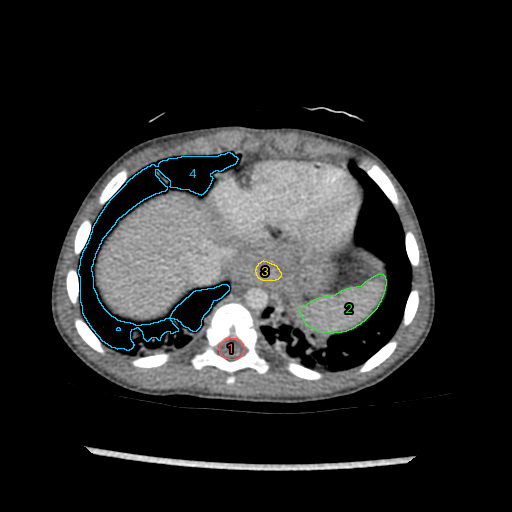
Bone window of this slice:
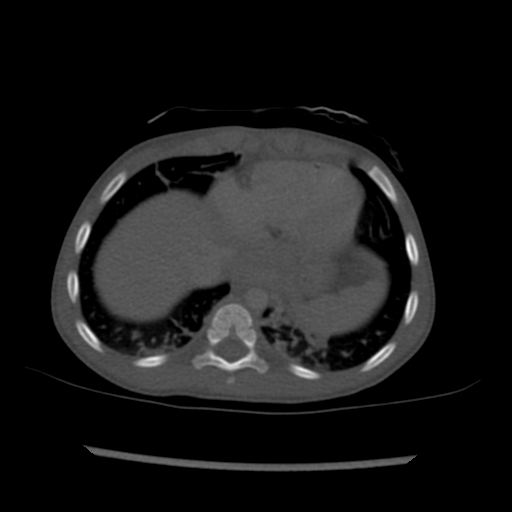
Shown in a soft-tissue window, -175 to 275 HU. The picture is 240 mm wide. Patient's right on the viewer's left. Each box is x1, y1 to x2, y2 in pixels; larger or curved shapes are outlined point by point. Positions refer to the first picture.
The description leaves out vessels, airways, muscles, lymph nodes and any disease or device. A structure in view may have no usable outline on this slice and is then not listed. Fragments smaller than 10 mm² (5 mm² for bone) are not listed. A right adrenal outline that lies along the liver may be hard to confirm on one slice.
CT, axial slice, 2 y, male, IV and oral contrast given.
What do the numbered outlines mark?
1: spinal canal
2: spleen
3: esophagus
4: right lung
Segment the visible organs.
Right lung at outline [227, 152, 238, 158, 236, 163, 211, 173, 211, 183, 201, 195, 188, 189, 170, 187, 170, 181, 156, 169, 155, 174, 167, 189, 144, 199, 116, 221, 102, 239, 91, 270, 93, 287, 103, 307, 118, 320, 136, 325, 168, 318, 175, 307, 195, 290, 221, 284, 227, 284, 229, 290, 213, 301, 196, 331, 171, 318, 178, 331, 167, 331, 160, 340, 152, 337, 146, 341, 137, 327, 130, 332, 134, 344, 131, 349, 111, 347, 91, 328, 80, 302, 80, 258, 98, 216, 130, 178, 151, 164, 157, 166, 168, 158, 217, 156]. The liver is at outline [170, 191, 203, 199, 221, 231, 254, 250, 229, 263, 217, 282, 190, 289, 163, 315, 148, 320, 126, 319, 106, 306, 96, 287, 96, 258, 108, 235, 128, 213]. Heart: outline [263, 160, 316, 160, 340, 165, 349, 171, 361, 200, 349, 238, 342, 247, 332, 252, 319, 252, 297, 245, 246, 242, 230, 236, 221, 228, 209, 205, 213, 186, 227, 172]. The spinal canal is at outline [226, 338, 237, 338, 243, 344, 244, 352, 240, 357, 236, 359, 228, 359, 223, 357, 219, 353, 219, 345]. Esophagus at x1=255 y1=260 x2=281 y2=280. The spleen is at outline [377, 274, 383, 274, 386, 279, 383, 296, 377, 308, 360, 324, 346, 331, 330, 333, 313, 329, 304, 322, 298, 310, 299, 306, 302, 307, 319, 297, 334, 295, 346, 288, 360, 286]. Left lung: outline [353, 167, 366, 174, 395, 211, 403, 232, 403, 247, 411, 276, 403, 312, 391, 336, 360, 363, 333, 369, 326, 360, 330, 349, 329, 340, 364, 327, 384, 305, 390, 290, 388, 264, 357, 238, 362, 232, 359, 221, 366, 190, 351, 171]. Bones: x1=66 y1=271 x2=78 y2=302; x1=75 y1=221 x2=90 y2=253; x1=76 y1=320 x2=102 y2=352; x1=100 y1=172 x2=125 y2=202; x1=134 y1=354 x2=165 y2=368; outline [231, 303, 240, 304, 249, 312, 252, 319, 252, 327, 256, 333, 253, 349, 267, 366, 267, 369, 263, 373, 252, 367, 228, 371, 214, 365, 204, 365, 199, 369, 194, 366, 192, 361, 196, 356, 208, 350, 211, 350, 229, 362, 235, 361, 249, 352, 249, 348, 236, 335, 236, 329, 233, 325, 229, 328, 228, 335, 216, 344, 212, 345, 208, 340, 207, 330, 211, 326, 214, 314, 220, 307]; x1=228 y1=378 x2=233 y2=382; x1=290 y1=364 x2=319 y2=379; x1=362 y1=342 x2=395 y2=371; outline [375, 165, 386, 175, 391, 182, 397, 196, 397, 201, 394, 202, 369, 175, 368, 170]; x1=404 y1=291 x2=418 y2=324; x1=406 y1=233 x2=419 y2=264. The skin surface is at outline [232, 126, 296, 128, 341, 138, 381, 161, 405, 194, 429, 263, 433, 316, 429, 330, 415, 352, 376, 383, 344, 396, 300, 404, 148, 395, 121, 387, 97, 373, 76, 355, 58, 330, 52, 310, 56, 266, 70, 226, 101, 176, 126, 152, 148, 140, 191, 130].